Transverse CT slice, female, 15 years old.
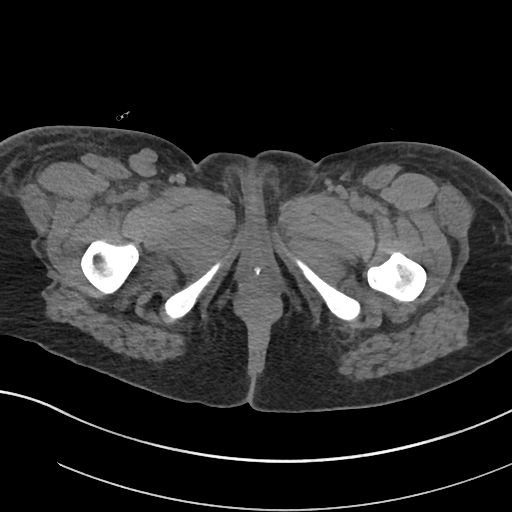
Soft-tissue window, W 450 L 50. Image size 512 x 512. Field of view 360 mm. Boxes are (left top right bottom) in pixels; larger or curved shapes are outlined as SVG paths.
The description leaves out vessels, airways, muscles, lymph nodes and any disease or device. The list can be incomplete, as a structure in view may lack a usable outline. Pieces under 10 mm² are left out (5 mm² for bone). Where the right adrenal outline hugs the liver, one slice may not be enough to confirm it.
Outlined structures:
Right proximal femur at (80 239 139 294); 11.3 cm². Left proximal femur: (366 250 427 301); 10.4 cm². Other bones: outline M216 265H218L217 269L200 290L192 306L183 315L174 318L171 317L166 311V302L172 296L181 292L196 282Z; outline M299 261L329 286L349 298L355 300L359 305L358 313L351 319H344L335 314L330 309L325 299L316 287L307 278L298 264Z. Skin surface at outline M60 124L144 132L174 144L197 159L218 152L258 154L283 150L317 160L376 142H422L454 150L474 160L511 189L510 353L456 381L393 403L361 409L278 413L247 405L214 407L177 401L69 361L30 341L1 335L0 141L31 128Z.